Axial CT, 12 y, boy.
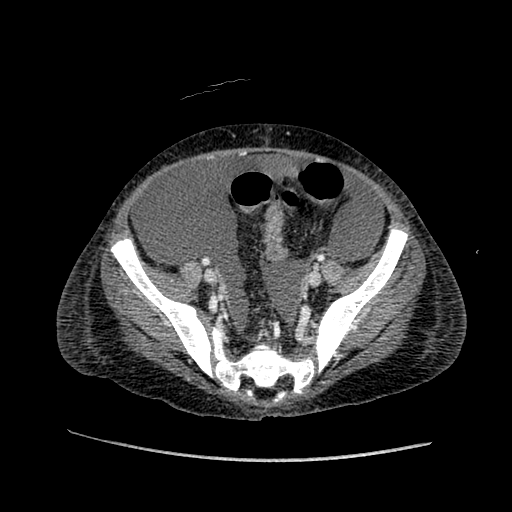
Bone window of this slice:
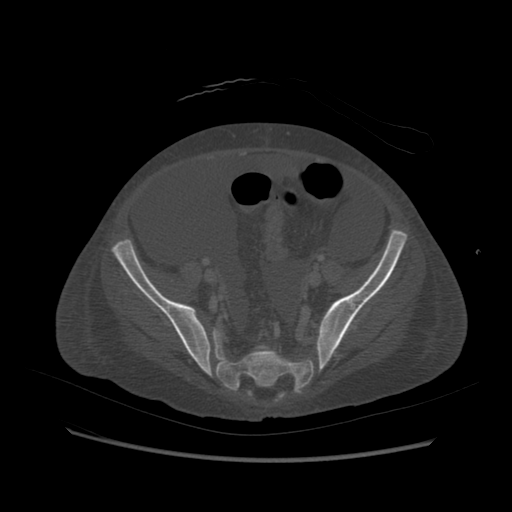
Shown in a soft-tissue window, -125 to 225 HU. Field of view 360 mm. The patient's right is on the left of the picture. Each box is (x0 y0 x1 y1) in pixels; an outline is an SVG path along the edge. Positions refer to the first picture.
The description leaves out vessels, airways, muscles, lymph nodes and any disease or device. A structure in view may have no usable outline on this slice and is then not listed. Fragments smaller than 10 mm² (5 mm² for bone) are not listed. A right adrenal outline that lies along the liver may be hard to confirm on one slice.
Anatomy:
Large bowel: outline M314 159L331 162L341 169L345 179L343 192L327 208L302 197L297 209L286 210L283 242L289 254L280 262H269L263 242L267 204L264 203L249 213L241 211L230 197L229 183L241 172L256 170L265 173L283 188L297 190L298 169Z. Bone at outline M125 239L131 241L142 269L156 289L168 299L191 306L195 310L196 317L204 327L210 344L209 362L212 374L210 376L187 352L169 318L136 286L114 255L111 250L112 247Z; outline M215 328L220 330L221 350L229 362H238L254 351L266 349L274 351L278 356L291 362L310 360L313 364V374L308 383L300 388V392L294 390L295 378L290 372L279 375L271 385H258L250 375L242 372L238 376V387L235 390L231 389L225 386L216 375L215 368L220 360L214 353L215 346L212 332Z; outline M393 229L400 230L407 236L391 275L378 292L360 308L353 318L355 321L351 322L353 327L344 334L334 350L335 354L319 371L316 341L322 318L336 300L355 291L368 278L378 264Z. Body surface (skin): outline M248 123L302 126L333 136L377 165L407 196L447 261L465 307V337L457 357L445 370L414 387L366 403L306 415L250 421L186 413L161 401L135 394L107 379L81 373L64 359L56 336L60 296L78 257L122 188L148 161L176 142L209 128Z.